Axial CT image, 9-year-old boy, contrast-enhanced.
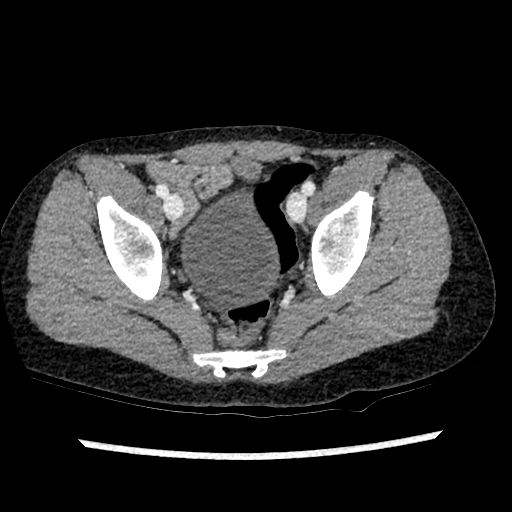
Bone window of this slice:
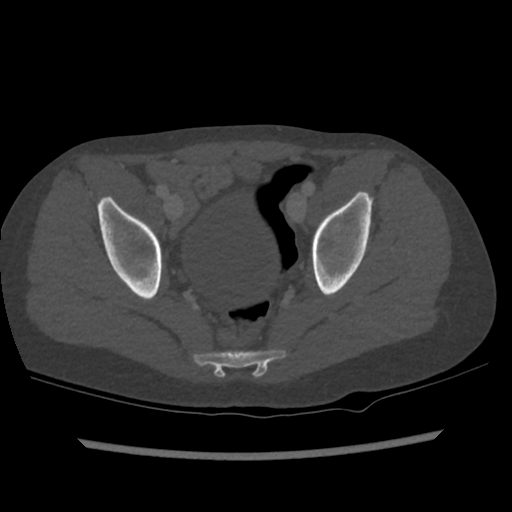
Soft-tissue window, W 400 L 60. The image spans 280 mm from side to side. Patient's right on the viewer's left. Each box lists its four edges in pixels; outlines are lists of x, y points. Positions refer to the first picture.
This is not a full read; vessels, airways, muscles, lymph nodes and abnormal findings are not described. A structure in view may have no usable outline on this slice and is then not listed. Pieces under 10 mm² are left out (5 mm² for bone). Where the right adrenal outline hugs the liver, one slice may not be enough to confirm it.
Structures:
| Organ or tissue | Where |
|---|---|
| Small bowel | outline (235, 155) (261, 162) (263, 169) (259, 176) (249, 182) (236, 179) (224, 190) (208, 197) (177, 241) (171, 242) (168, 239) (168, 226) (180, 218) (185, 203) (170, 186) (146, 176) (144, 172) (146, 163) (151, 160) (172, 160) (191, 165) (207, 165) (226, 161) |
| Large bowel | outline (263, 296) (269, 296) (272, 299) (272, 310) (259, 337) (253, 343) (246, 345) (220, 346) (217, 341) (216, 333) (218, 327) (222, 323) (222, 312) (227, 308) (245, 304); outline (300, 158) (313, 160) (318, 169) (293, 188) (283, 202) (283, 209) (299, 240) (301, 258) (293, 276) (285, 283) (277, 285) (278, 252) (254, 204) (253, 190) (255, 185) (276, 166) (287, 160) |
| Bladder | outline (235, 193) (251, 199) (273, 244) (277, 271) (270, 287) (260, 296) (236, 304) (219, 304) (208, 300) (189, 280) (182, 266) (180, 249) (185, 233) (195, 220) (214, 202) |
| Bone | outline (104, 196) (111, 196) (122, 209) (147, 224) (158, 239) (162, 255) (162, 273) (158, 290) (151, 299) (145, 300) (136, 295) (118, 277) (108, 259) (97, 212) (97, 203); outline (268, 350) (284, 350) (286, 354) (284, 357) (270, 361) (267, 364) (266, 371) (258, 377) (255, 377) (252, 374) (257, 367) (256, 364) (242, 367) (223, 366) (221, 368) (225, 375) (223, 377) (219, 377) (214, 374) (215, 368) (212, 365) (206, 364) (201, 366) (194, 361) (193, 357) (194, 354) (218, 353) (226, 351) (264, 352); outline (358, 191) (365, 191) (373, 198) (366, 251) (345, 285) (327, 296) (318, 287) (313, 273) (311, 259) (313, 236) (319, 223) |
| Body surface (skin) | outline (244, 125) (289, 126) (320, 132) (382, 136) (410, 149) (439, 171) (467, 207) (485, 247) (493, 275) (493, 317) (487, 333) (475, 349) (453, 367) (416, 383) (383, 391) (353, 393) (331, 403) (292, 409) (181, 407) (153, 403) (75, 385) (30, 368) (18, 349) (1, 299) (0, 271) (1, 222) (25, 186) (56, 158) (94, 140) |